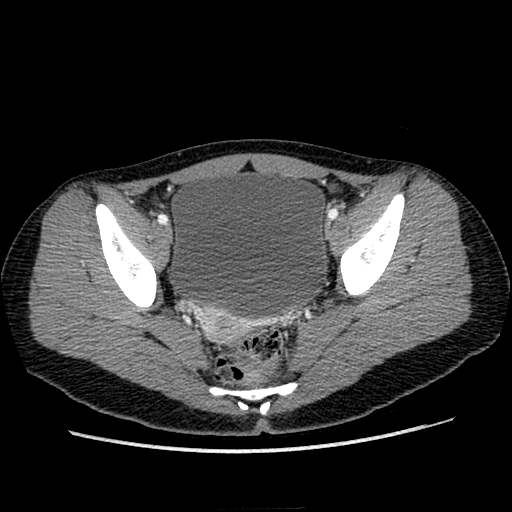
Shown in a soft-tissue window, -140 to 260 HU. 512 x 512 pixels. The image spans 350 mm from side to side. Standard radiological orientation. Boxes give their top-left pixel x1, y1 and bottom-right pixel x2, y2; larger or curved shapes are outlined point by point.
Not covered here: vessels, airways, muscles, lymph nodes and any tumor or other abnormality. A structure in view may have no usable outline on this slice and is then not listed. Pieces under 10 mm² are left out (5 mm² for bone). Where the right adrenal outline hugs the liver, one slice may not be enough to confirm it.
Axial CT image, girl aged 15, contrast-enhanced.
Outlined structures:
Urinary bladder at outline [237, 173, 268, 173, 297, 178, 315, 186, 323, 195, 321, 231, 325, 279, 313, 298, 284, 313, 247, 317, 216, 305, 190, 302, 181, 297, 172, 285, 171, 265, 176, 246, 172, 201, 175, 194, 196, 180]; 91.5 cm². The rectum is at outline [262, 325, 276, 327, 281, 335, 282, 351, 278, 375, 273, 380, 260, 384, 234, 385, 215, 380, 211, 372, 214, 360, 228, 352, 247, 332]; 14.7 cm². Uterus and cervix at x1=198 y1=307 x2=245 y2=344; 6.0 cm². Bones: outline [99, 204, 108, 208, 126, 237, 150, 261, 154, 269, 156, 292, 151, 304, 145, 308, 132, 302, 112, 277, 101, 248, 95, 211]; outline [290, 383, 296, 384, 296, 386, 290, 393, 282, 395, 276, 392, 265, 395, 258, 399, 249, 399, 229, 393, 214, 395, 209, 390, 210, 388, 215, 387, 230, 391, 247, 391, 255, 389, 274, 388]; x1=238 y1=402 x2=247 y2=410; x1=260 y1=402 x2=269 y2=414; outline [397, 194, 403, 196, 404, 206, 392, 256, 382, 274, 367, 290, 361, 294, 350, 294, 345, 288, 341, 275, 341, 257, 349, 246, 371, 229, 370, 226, 378, 220]. Skin surface at outline [244, 138, 307, 142, 370, 158, 411, 162, 436, 172, 450, 182, 481, 215, 510, 272, 510, 296, 494, 341, 442, 379, 347, 425, 296, 437, 261, 437, 250, 441, 189, 439, 157, 433, 98, 413, 34, 376, 24, 363, 10, 326, 1, 295, 0, 271, 2, 261, 29, 215, 60, 185, 80, 174, 136, 164, 199, 144].